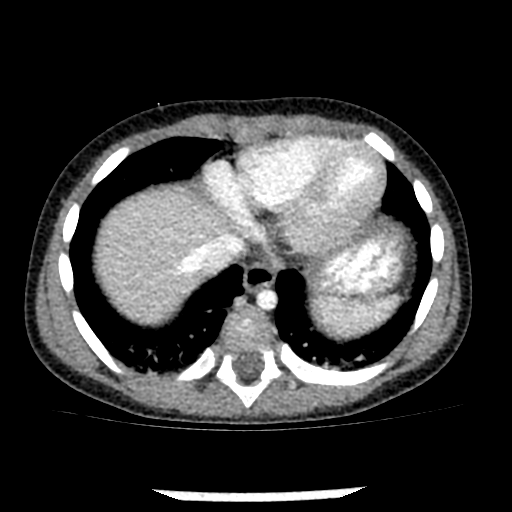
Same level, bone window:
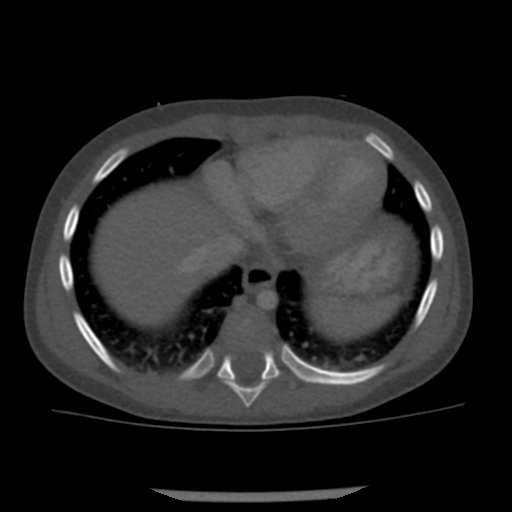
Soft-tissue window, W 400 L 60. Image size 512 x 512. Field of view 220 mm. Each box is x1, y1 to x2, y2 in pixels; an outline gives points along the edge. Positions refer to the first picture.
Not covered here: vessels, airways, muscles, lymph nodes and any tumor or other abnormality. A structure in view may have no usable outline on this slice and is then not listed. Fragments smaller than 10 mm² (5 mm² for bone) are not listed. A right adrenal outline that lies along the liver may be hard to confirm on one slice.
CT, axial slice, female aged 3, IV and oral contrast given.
Anatomy:
Right lung at outline [173, 138, 215, 140, 219, 146, 184, 175, 176, 174, 170, 165, 167, 177, 159, 177, 123, 193, 108, 203, 97, 218, 92, 232, 87, 234, 89, 246, 86, 259, 90, 283, 107, 310, 99, 318, 112, 315, 125, 327, 112, 338, 106, 329, 98, 334, 80, 308, 74, 285, 70, 245, 78, 228, 80, 213, 96, 187, 125, 160]; x1=194 y1=319 x2=217 y2=343; outline [233, 268, 236, 268, 239, 271, 239, 285, 241, 291, 239, 293, 235, 293, 231, 297, 231, 301, 227, 305, 213, 305, 211, 307, 202, 307, 198, 309, 195, 304, 195, 301, 200, 297, 204, 289, 219, 278, 228, 274]; area 14.5 cm². Left lung at x1=276 y1=305 x2=306 y2=341; outline [389, 166, 392, 166, 411, 187, 413, 196, 425, 217, 429, 229, 428, 275, 422, 288, 418, 284, 422, 272, 422, 265, 424, 263, 422, 250, 420, 248, 420, 239, 416, 234, 412, 223, 409, 223, 398, 213, 387, 211, 384, 206, 384, 198, 388, 189]; area 4.8 cm². Heart: outline [300, 134, 342, 135, 365, 143, 381, 156, 386, 178, 378, 204, 351, 237, 318, 255, 287, 258, 270, 253, 249, 239, 204, 192, 199, 171, 206, 162, 230, 150]; area 31.7 cm². Esophagus: x1=243 y1=263 x2=276 y2=293; area 1.5 cm². The liver is at outline [180, 181, 192, 181, 253, 249, 240, 263, 227, 265, 195, 287, 164, 327, 147, 327, 123, 315, 105, 296, 93, 269, 94, 242, 104, 218, 121, 201, 142, 190]; area 27.8 cm². Spleen: outline [310, 291, 354, 299, 371, 299, 399, 293, 403, 296, 403, 300, 396, 311, 372, 331, 352, 339, 336, 340, 322, 333, 315, 325, 309, 306, 308, 293]; area 5.9 cm². Stomach at outline [384, 219, 397, 222, 407, 233, 411, 244, 410, 272, 399, 288, 374, 297, 354, 297, 326, 293, 310, 286, 303, 272, 308, 261, 336, 250, 373, 223]; area 10.8 cm². Bone: x1=58 y1=253 x2=72 y2=291; x1=62 y1=204 x2=78 y2=241; outline [75, 311, 78, 312, 84, 319, 113, 362, 120, 370, 119, 372, 110, 368, 89, 346, 80, 333, 74, 321, 73, 313]; x1=92 y1=148 x2=128 y2=183; outline [208, 348, 212, 351, 214, 355, 213, 366, 206, 373, 198, 378, 193, 378, 189, 380, 179, 380, 178, 377, 194, 364]; outline [262, 350, 272, 351, 274, 362, 280, 371, 280, 374, 277, 377, 272, 378, 258, 396, 247, 407, 239, 396, 217, 376, 217, 373, 224, 357, 226, 355, 229, 355, 232, 358, 231, 368, 235, 374, 235, 381, 241, 386, 245, 387, 256, 385, 261, 381, 261, 373, 265, 365, 263, 359, 264, 354, 261, 351]; outline [284, 344, 286, 344, 303, 361, 323, 369, 349, 372, 370, 368, 380, 364, 386, 365, 374, 376, 354, 385, 337, 386, 306, 382, 297, 377, 282, 361, 280, 355, 281, 347]; x1=364 y1=132 x2=394 y2=160; x1=414 y1=180 x2=432 y2=212; x1=414 y1=278 x2=438 y2=329; x1=430 y1=224 x2=444 y2=261. The body surface (skin) is at outline [292, 96, 340, 100, 383, 116, 412, 137, 443, 174, 463, 220, 472, 287, 467, 328, 450, 359, 420, 385, 367, 411, 329, 420, 271, 425, 184, 423, 140, 417, 97, 401, 54, 375, 37, 356, 28, 337, 25, 286, 42, 208, 54, 183, 72, 158, 111, 126, 157, 106, 196, 100].